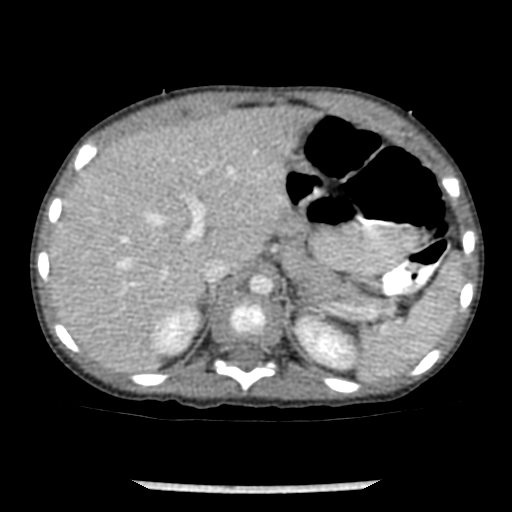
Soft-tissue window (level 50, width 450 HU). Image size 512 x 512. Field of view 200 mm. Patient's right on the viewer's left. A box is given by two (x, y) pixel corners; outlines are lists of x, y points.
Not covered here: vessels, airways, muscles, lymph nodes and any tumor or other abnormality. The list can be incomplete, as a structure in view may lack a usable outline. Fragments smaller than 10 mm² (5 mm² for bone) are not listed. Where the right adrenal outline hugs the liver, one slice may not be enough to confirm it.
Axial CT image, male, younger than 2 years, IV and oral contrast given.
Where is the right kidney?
Outline (183, 306) (196, 308) (200, 312) (199, 328) (195, 336) (187, 347) (176, 355) (163, 356) (156, 353) (150, 344) (150, 335) (154, 325) (164, 315).
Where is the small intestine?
Outline (326, 193) (343, 197) (362, 226) (402, 228) (430, 234) (448, 222) (449, 231) (417, 244) (377, 275) (346, 273) (321, 263) (307, 248) (306, 204).
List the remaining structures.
- Liver: outline (272, 106) (299, 106) (320, 114) (302, 127) (293, 153) (283, 168) (279, 184) (279, 216) (264, 247) (239, 268) (218, 257) (210, 257) (203, 263) (204, 290) (201, 296) (164, 312) (149, 328) (147, 344) (161, 359) (157, 369) (129, 372) (94, 357) (64, 325) (56, 308) (51, 279) (51, 253) (57, 225) (79, 177) (105, 149) (135, 132) (234, 110)
- Right adrenal gland: (202, 288)-(214, 326)
- Spinal canal: (230, 343)-(261, 368)
- Pancreas: outline (286, 238) (296, 238) (300, 240) (303, 243) (306, 254) (313, 261) (335, 272) (365, 294) (387, 299) (390, 302) (389, 305) (382, 309) (370, 309) (344, 303) (338, 295) (337, 282) (326, 273) (313, 273) (295, 280) (288, 278) (284, 273) (281, 259) (281, 242)
- Stomach: outline (294, 163) (303, 164) (317, 171) (323, 177) (325, 183) (323, 191) (303, 202) (302, 211) (304, 225) (298, 230) (293, 230) (287, 227) (282, 214) (282, 187) (284, 173) (286, 169); outline (315, 275) (323, 275) (330, 278) (336, 285) (335, 291) (330, 297) (326, 299) (314, 302) (306, 301) (300, 295) (299, 282) (304, 278)
- Left adrenal gland: (285, 298)-(301, 332)
- Left kidney: outline (303, 314) (311, 314) (321, 318) (355, 338) (358, 353) (355, 365) (352, 368) (337, 370) (327, 367) (314, 360) (306, 352) (294, 331) (296, 319)
- Large intestine: outline (325, 114) (338, 115) (359, 126) (373, 128) (386, 141) (404, 146) (428, 164) (437, 174) (443, 189) (448, 212) (446, 220) (429, 232) (405, 226) (361, 223) (355, 207) (337, 185) (309, 164) (301, 152) (300, 142) (305, 129); outline (443, 236) (449, 238) (449, 246) (428, 282) (413, 293) (385, 295) (382, 290) (382, 277) (398, 265) (411, 251) (431, 240)
- Spleen: outline (452, 250) (461, 254) (462, 279) (454, 315) (442, 336) (413, 367) (401, 375) (382, 381) (360, 381) (357, 376) (361, 353) (360, 329) (387, 321) (401, 325) (413, 305) (434, 281)
- Skeleton: (38, 252)-(49, 279); (48, 198)-(62, 222); (55, 325)-(78, 351); (74, 144)-(96, 169); (132, 373)-(166, 385); outline (219, 360) (225, 363) (227, 366) (235, 366) (246, 373) (258, 367) (265, 367) (269, 363) (271, 363) (274, 366) (272, 368) (274, 372) (270, 376) (260, 377) (247, 388) (244, 389) (242, 385) (233, 377) (226, 374) (218, 373) (215, 363); outline (254, 305) (259, 307) (264, 316) (263, 324) (251, 327) (248, 330) (247, 329) (238, 331) (232, 324) (231, 319) (234, 310) (241, 306) (249, 308); (325, 378)-(358, 392); (412, 350)-(439, 374); (460, 283)-(472, 308); (463, 231)-(474, 254)
- Outer skin contour: outline (228, 84) (328, 86) (383, 98) (425, 125) (459, 169) (471, 195) (482, 234) (484, 266) (481, 292) (471, 324) (456, 351) (433, 376) (411, 392) (383, 403) (317, 409) (195, 409) (162, 402) (132, 401) (109, 395) (85, 382) (59, 359) (48, 344) (34, 306) (30, 251) (40, 205) (69, 151) (90, 128) (134, 102) (175, 89)